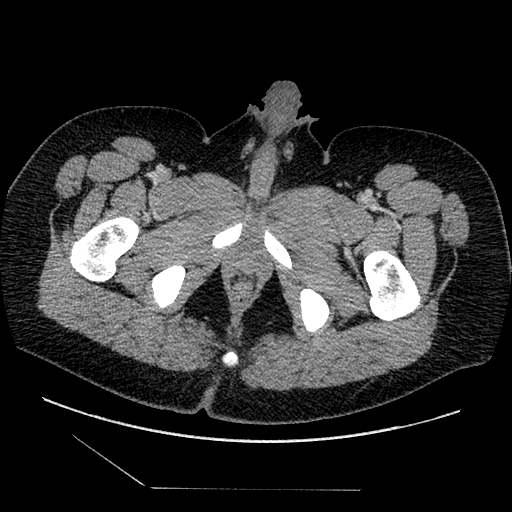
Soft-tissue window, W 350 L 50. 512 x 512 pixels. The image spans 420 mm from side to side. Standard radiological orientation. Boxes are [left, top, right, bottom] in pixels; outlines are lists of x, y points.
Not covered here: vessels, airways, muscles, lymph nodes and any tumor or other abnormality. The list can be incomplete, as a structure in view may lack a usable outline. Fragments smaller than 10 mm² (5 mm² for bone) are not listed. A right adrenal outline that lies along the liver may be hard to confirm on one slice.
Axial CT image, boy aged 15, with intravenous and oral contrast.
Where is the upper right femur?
Outline 120,217 129,218 137,224 139,230 135,242 129,250 113,262 115,268 109,278 103,281 87,278 71,262 74,245 96,225.
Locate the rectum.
Outline 243,282 250,285 252,289 252,294 245,303 239,305 232,300 231,293 235,285.
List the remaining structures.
Upper left femur: outline 376,251 384,251 395,257 407,270 418,293 416,307 412,311 393,319 382,319 370,308 372,291 363,270 363,261 367,255
Remaining bones: outline 174,265 180,265 185,271 182,284 175,299 170,304 161,307 157,303 153,295 153,289 151,286 152,280 160,272; outline 236,224 241,224 240,234 238,238 230,244 221,247 215,247 213,245 213,239 215,236; [224, 352, 236, 362]; outline 267,231 285,248 291,261 290,267 287,267 278,261 267,249 264,243 264,236; outline 304,289 311,289 321,296 327,304 329,311 328,316 323,325 314,331 309,331 306,328 301,316 300,293
Body surface (skin): outline 279,81 296,86 301,110 311,120 315,137 324,144 349,128 394,126 448,138 479,161 495,189 511,253 509,295 488,358 404,397 343,417 293,425 246,425 221,421 204,413 177,413 136,403 22,350 14,338 1,290 1,221 12,183 40,144 72,118 112,106 173,108 192,116 213,132 258,104 269,87